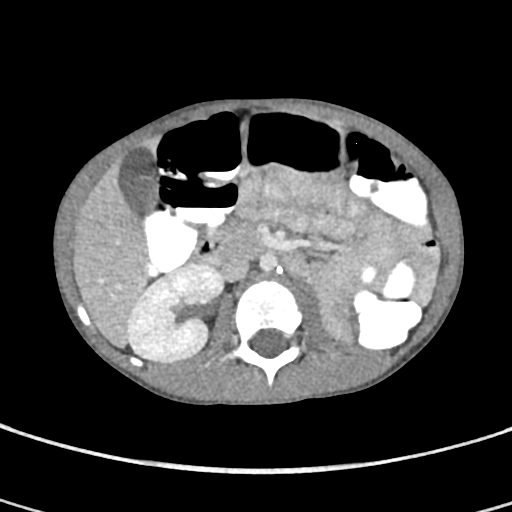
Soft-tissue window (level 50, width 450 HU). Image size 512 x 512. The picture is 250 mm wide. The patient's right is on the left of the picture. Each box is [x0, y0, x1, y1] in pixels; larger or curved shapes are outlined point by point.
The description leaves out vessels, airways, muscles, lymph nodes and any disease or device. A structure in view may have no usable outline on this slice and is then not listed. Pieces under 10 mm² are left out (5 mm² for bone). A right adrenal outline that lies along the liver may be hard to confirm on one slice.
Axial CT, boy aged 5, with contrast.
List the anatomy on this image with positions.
Spinal canal: [251, 329, 288, 359]. The liver is at outline 119,157 118,189 131,211 141,218 148,254 148,284 127,316 127,343 123,348 105,338 92,321 77,284 72,256 80,212 101,175; [140, 135, 159, 148]. Gallbladder: [118, 146, 156, 215]. Spleen at outline 438,250 440,252 440,255 435,285 429,302 423,305 420,300 420,289 423,281 434,267. Stomach: outline 262,110 299,112 333,123 342,137 343,162 340,167 328,175 308,174 281,166 249,169 243,149 246,117 251,112. Pancreas: outline 231,218 237,218 249,222 258,230 261,236 261,241 267,249 263,254 255,259 251,259 238,252 234,234 231,229 225,224. Duodenum at outline 220,226 229,229 231,232 236,245 235,251 220,267 214,267 203,261 188,262 200,239 203,236 212,235. The small intestine is at outline 270,167 318,177 332,176 342,167 347,188 382,212 413,227 425,226 428,220 431,224 432,234 439,244 433,266 421,281 419,292 417,273 406,259 398,260 387,272 372,262 362,265 357,288 351,296 353,345 339,345 326,335 315,292 290,273 280,259 282,253 298,250 325,261 341,243 315,233 292,235 287,227 276,221 252,222 234,215 241,198 242,181 250,174. Large intestine: outline 228,109 239,110 245,118 242,140 244,164 239,177 237,205 211,234 200,236 185,263 150,279 150,253 143,219 158,204 155,156 158,142 168,128; outline 349,130 364,132 377,138 413,171 427,198 428,214 425,224 416,226 403,221 349,188 344,158 344,135; outline 400,261 408,263 415,272 416,292 422,316 400,345 385,350 363,347 357,341 352,313 353,297 359,287 362,268 365,264 372,264 388,273. Right kidney at outline 191,263 207,264 217,270 223,279 223,286 211,303 184,305 173,321 180,325 193,317 201,319 207,327 205,343 196,353 178,361 155,361 139,356 127,335 128,319 134,306 152,284. Bones: [78, 306, 89, 324]; [132, 358, 140, 365]; outline 261,281 275,281 286,288 293,296 297,310 301,314 301,320 291,334 287,335 275,327 261,327 246,341 251,350 268,359 278,356 293,346 298,348 297,355 277,369 271,384 268,383 267,375 261,367 237,355 229,356 241,344 235,319 240,298 249,287. Skin surface at outline 225,100 317,100 348,108 406,138 447,179 457,201 463,228 463,271 459,288 447,316 425,346 378,383 345,395 278,405 179,403 145,389 107,363 84,340 72,322 56,279 53,242 58,208 78,171 101,150 141,126 189,106.